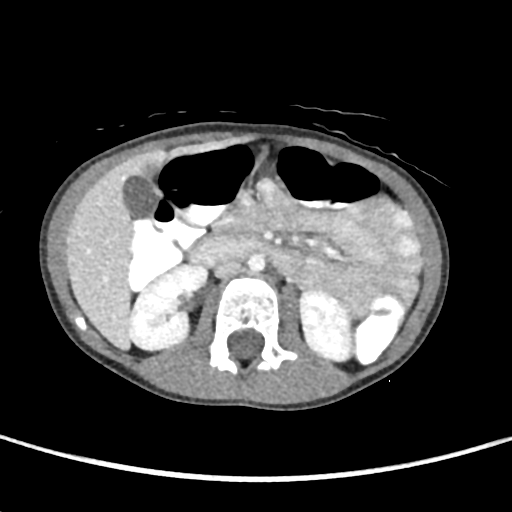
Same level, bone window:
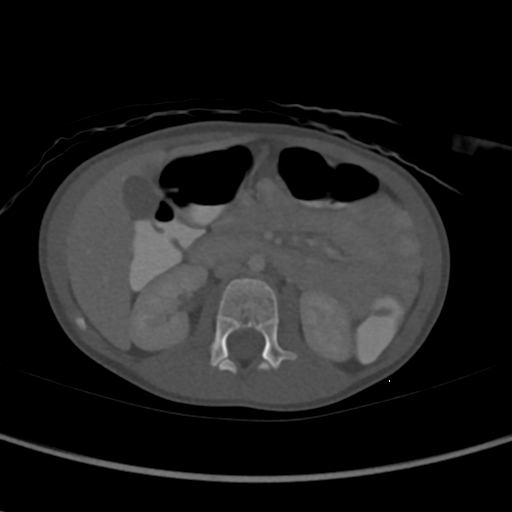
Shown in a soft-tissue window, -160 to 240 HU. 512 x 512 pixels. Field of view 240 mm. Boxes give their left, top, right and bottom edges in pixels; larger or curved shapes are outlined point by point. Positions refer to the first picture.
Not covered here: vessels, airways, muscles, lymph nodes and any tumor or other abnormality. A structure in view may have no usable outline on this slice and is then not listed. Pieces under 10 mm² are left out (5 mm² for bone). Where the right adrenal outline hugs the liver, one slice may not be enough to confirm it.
Axial CT image, girl, 4 years old, with contrast.
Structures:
[{"structure": "vertebral canal", "location": ["outline (240, 335) (251, 335) (258, 340) (259, 350) (253, 357) (241, 358) (234, 353) (233, 343) (234, 340)"]},
{"structure": "liver", "location": ["outline (246, 135) (256, 137) (173, 155) (152, 172) (129, 173) (121, 181) (119, 196) (130, 224) (126, 269) (129, 347) (127, 350) (117, 347) (90, 321) (70, 284) (66, 247) (78, 204) (103, 176) (133, 156) (151, 150) (169, 151) (178, 146)"], "area": "area 21.4 cm²"},
{"structure": "gallbladder", "location": ["outline (132, 175) (139, 175) (146, 178) (152, 184) (156, 192) (156, 201) (153, 210) (148, 216) (143, 218) (133, 217) (126, 208) (122, 198) (122, 185) (124, 181)"], "area": "area 2.7 cm²"},
{"structure": "stomach", "location": ["left=259, top=161, right=270, bottom=175"]},
{"structure": "duodenum", "location": ["outline (221, 234) (250, 234) (257, 236) (299, 256) (304, 261) (303, 265) (296, 273) (292, 275) (286, 274) (259, 250) (249, 252) (242, 259) (227, 260) (213, 267) (187, 258) (189, 251) (198, 241) (208, 236)"], "area": "area 5.6 cm²"},
{"structure": "small bowel", "location": ["outline (265, 177) (270, 178) (292, 203) (305, 210) (344, 211) (382, 196) (399, 204) (413, 224) (421, 254) (417, 271) (419, 284) (409, 307) (399, 295) (379, 292) (370, 300) (366, 313) (353, 319) (346, 307) (326, 289) (299, 287) (295, 279) (308, 257) (334, 263) (354, 261) (351, 255) (344, 255) (326, 233) (281, 230) (212, 233) (212, 226) (244, 192)"], "area": "area 28.3 cm²"},
{"structure": "large bowel", "location": ["outline (235, 144) (247, 145) (256, 157) (239, 197) (187, 248) (178, 264) (154, 277) (140, 290) (133, 291) (128, 280) (132, 221) (145, 220) (155, 211) (159, 196) (156, 176) (160, 168) (177, 156)", "outline (289, 143) (314, 146) (323, 151) (332, 162) (348, 159) (364, 165) (380, 178) (379, 195) (353, 207) (341, 209) (298, 205) (282, 188) (273, 165) (277, 149)", "outline (380, 294) (391, 294) (401, 299) (405, 306) (405, 316) (402, 324) (381, 353) (372, 362) (363, 364) (353, 352) (354, 332) (369, 312) (373, 299)"], "area": "area 37.5 cm²"},
{"structure": "right kidney", "location": ["outline (185, 264) (196, 264) (207, 271) (205, 283) (180, 307) (185, 310) (188, 319) (186, 338) (168, 348) (145, 350) (138, 347) (129, 335) (130, 317) (138, 296) (154, 281)"], "area": "area 9.5 cm²"},
{"structure": "left kidney", "location": ["outline (310, 290) (327, 292) (346, 312) (351, 335) (351, 353) (344, 361) (334, 361) (317, 355) (311, 350) (306, 341) (300, 315) (299, 299) (303, 292)"], "area": "area 6.4 cm²"},
{"structure": "bone", "location": ["outline (241, 278) (262, 280) (276, 296) (277, 343) (283, 350) (294, 353) (296, 357) (282, 360) (275, 369) (258, 368) (264, 361) (261, 354) (265, 339) (263, 334) (252, 326) (240, 327) (227, 336) (228, 358) (236, 367) (235, 373) (220, 370) (210, 364) (210, 347) (215, 336) (216, 317) (222, 294) (232, 280)"]},
{"structure": "body surface (skin)", "location": ["outline (209, 120) (275, 123) (335, 132) (382, 152) (407, 170) (423, 187) (439, 215) (447, 240) (447, 286) (439, 313) (426, 337) (393, 372) (343, 399) (311, 409) (269, 411) (198, 405) (167, 399) (132, 383) (86, 354) (65, 332) (48, 299) (39, 261) (40, 229) (57, 189) (81, 164) (115, 145) (169, 126)"]}]